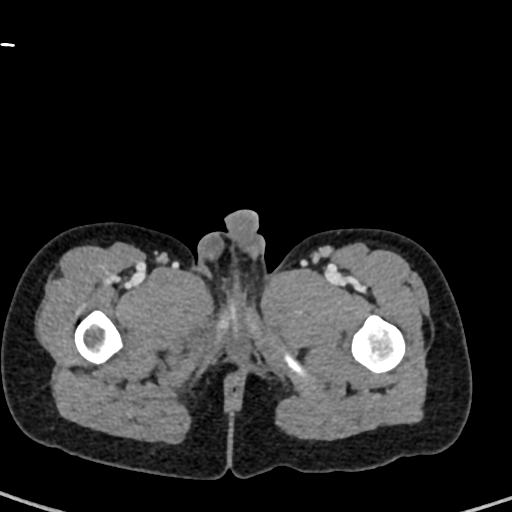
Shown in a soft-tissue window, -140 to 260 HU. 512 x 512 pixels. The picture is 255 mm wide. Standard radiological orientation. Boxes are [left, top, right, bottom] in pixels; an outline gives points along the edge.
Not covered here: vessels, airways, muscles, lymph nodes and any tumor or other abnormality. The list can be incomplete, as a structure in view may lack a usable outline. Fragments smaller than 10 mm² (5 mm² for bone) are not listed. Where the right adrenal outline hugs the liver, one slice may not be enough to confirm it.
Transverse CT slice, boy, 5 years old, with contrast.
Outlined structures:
Gonads (testes): [198, 232, 224, 260]; [240, 234, 264, 255]. The left proximal femur is at [352, 315, 404, 372]. The other bones are at [74, 310, 122, 363]; [286, 356, 301, 372]. Outer skin contour: outline 241,211 254,216 265,249 274,259 309,236 344,228 372,228 400,234 420,245 433,258 457,305 471,367 469,412 460,434 451,445 438,453 410,457 362,472 318,474 277,469 252,477 192,482 149,477 85,463 35,443 20,429 1,397 1,321 26,266 48,241 77,226 120,222 194,243 217,229 232,214.